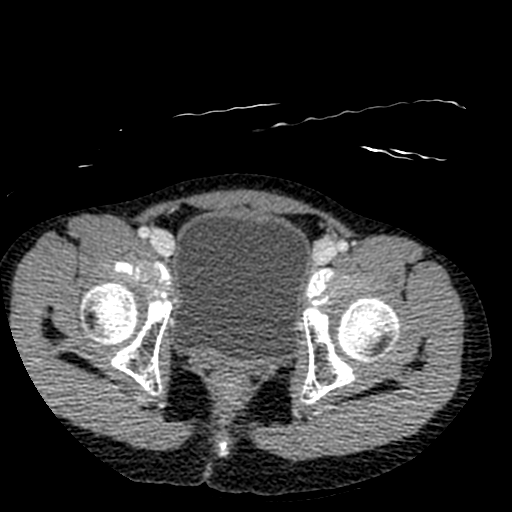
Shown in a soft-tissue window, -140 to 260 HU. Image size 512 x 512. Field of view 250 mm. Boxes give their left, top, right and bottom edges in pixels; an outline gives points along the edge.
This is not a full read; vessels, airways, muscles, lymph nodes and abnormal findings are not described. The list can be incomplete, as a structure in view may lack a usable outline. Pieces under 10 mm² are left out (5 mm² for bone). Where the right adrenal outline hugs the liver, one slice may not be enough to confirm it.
Axial CT, girl aged 7, IV and oral contrast given.
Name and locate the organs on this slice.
Upper right femur at outline (109, 285) (123, 287) (130, 294) (134, 308) (134, 323) (131, 332) (126, 338) (115, 344) (102, 343) (90, 336) (82, 326) (82, 302) (85, 295) (92, 290). The bladder is at outline (209, 212) (276, 216) (292, 223) (307, 239) (309, 260) (298, 314) (299, 338) (287, 355) (186, 354) (176, 347) (173, 322) (178, 281) (173, 259) (178, 234) (188, 221). Rectum: outline (219, 363) (229, 363) (241, 368) (249, 374) (252, 381) (249, 395) (243, 401) (229, 407) (218, 404) (212, 397) (205, 384) (206, 371) (213, 365). The upper left femur is at outline (368, 299) (385, 304) (395, 314) (398, 323) (397, 336) (391, 347) (381, 357) (372, 360) (359, 359) (349, 355) (340, 339) (340, 329) (348, 309) (355, 303). The remaining bones are at outline (166, 300) (171, 303) (171, 309) (161, 335) (158, 350) (157, 367) (160, 383) (157, 390) (150, 391) (144, 389) (132, 376) (113, 366) (111, 361) (117, 352) (127, 347) (142, 330) (148, 319) (150, 303) (157, 301) (163, 303); outline (117, 262) (124, 262) (130, 265) (134, 263) (154, 264) (157, 262) (162, 264) (169, 275) (168, 285) (165, 294) (157, 299) (153, 298) (151, 295) (152, 289) (148, 282) (148, 279) (141, 274) (129, 274) (125, 271) (117, 271) (115, 269) (115, 265); left=219, top=443, right=227, bottom=455; outline (325, 268) (334, 273) (348, 275) (354, 283) (351, 289) (338, 291) (330, 295) (325, 303) (316, 306) (322, 314) (327, 316) (327, 334) (334, 353) (352, 369) (354, 379) (329, 390) (313, 403) (307, 403) (303, 401) (305, 398) (302, 392) (309, 366) (308, 339) (303, 324) (303, 313) (308, 308) (314, 307) (311, 298) (307, 295) (310, 280) (316, 272). Body surface (skin): outline (226, 173) (256, 173) (292, 180) (364, 216) (405, 230) (452, 261) (475, 288) (489, 329) (487, 362) (452, 419) (425, 447) (401, 465) (353, 485) (278, 496) (146, 483) (120, 472) (85, 446) (54, 413) (35, 385) (20, 355) (1, 300) (1, 253) (25, 231) (54, 216) (136, 198) (184, 180).